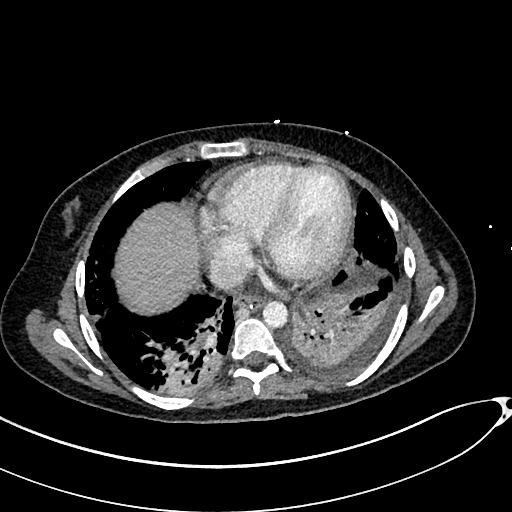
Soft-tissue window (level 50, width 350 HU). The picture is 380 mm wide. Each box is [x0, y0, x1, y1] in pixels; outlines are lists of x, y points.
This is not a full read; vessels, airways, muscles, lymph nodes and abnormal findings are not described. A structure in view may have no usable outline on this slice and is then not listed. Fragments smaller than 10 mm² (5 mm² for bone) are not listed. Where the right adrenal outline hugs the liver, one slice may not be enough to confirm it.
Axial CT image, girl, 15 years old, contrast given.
Structures:
- Spinal canal: [245, 351, 264, 368]
- Right lung: outline 182,162 207,162 208,166 180,198 160,200 144,207 131,221 118,240 108,276 117,302 130,313 145,318 167,314 198,294 220,303 212,315 195,324 194,334 175,340 178,348 164,346 153,339 145,343 155,351 142,357 151,357 157,362 151,372 159,373 161,377 158,383 148,388 123,372 104,347 96,326 101,316 90,312 86,303 86,262 98,227 115,202 135,184; [218, 304, 233, 352]; 59.8 cm²
- Left lung: [354, 190, 396, 271]; 12.0 cm²
- Heart: outline 257,157 288,157 324,164 339,170 351,188 355,209 348,245 332,275 315,287 286,296 252,289 224,292 215,288 204,272 193,214 194,199 205,181 217,170; 103.4 cm²
- Esophagus: [234, 293, 266, 315]; 2.8 cm²
- Right breast: [62, 195, 81, 236]; 3.2 cm²
- Liver: outline 168,202 183,204 191,214 199,257 200,285 195,293 172,308 155,315 142,315 120,300 113,275 115,255 122,237 138,217 148,208; 42.6 cm²
- Bones: outline 58,328 63,331 76,350 93,367 101,371 102,373 100,375 93,371 75,351 56,341 53,336 53,333; [75, 261, 84, 296]; outline 81,315 86,319 92,329 97,341 101,357 94,352 84,337 80,324; outline 138,170 143,177 131,185 115,200 114,197 119,189; outline 135,387 161,397 186,398 192,401 183,407 176,409 165,409 144,400 133,390; [204, 142, 244, 157]; outline 250,319 257,320 265,326 276,347 280,351 283,362 289,368 289,370 285,369 273,354 269,354 258,349 252,349 242,358 233,357 232,352 236,343 236,329 243,321; outline 271,363 275,364 278,369 277,371 268,374 258,382 259,392 257,394 254,392 254,382 252,380 245,376 234,376 233,374 239,368 244,368 252,372 261,372; outline 404,305 407,312 405,324 398,340 391,351 378,367 366,378 352,385 348,385 349,382 354,380 363,373 375,360 385,345 394,326 399,311; outline 382,200 386,202 395,213 397,218 397,229 395,229 391,225 386,217 381,206; [404, 248, 415, 276]; outline 438,286 443,289 441,298 425,317 420,320 420,317 426,306 431,292
- Skin surface: outline 257,122 304,124 349,134 382,152 412,180 459,241 473,274 473,316 459,348 433,369 357,403 310,415 242,423 163,423 120,415 70,399 20,368 1,345 1,300 26,260 42,220 58,196 97,166 148,140 185,130